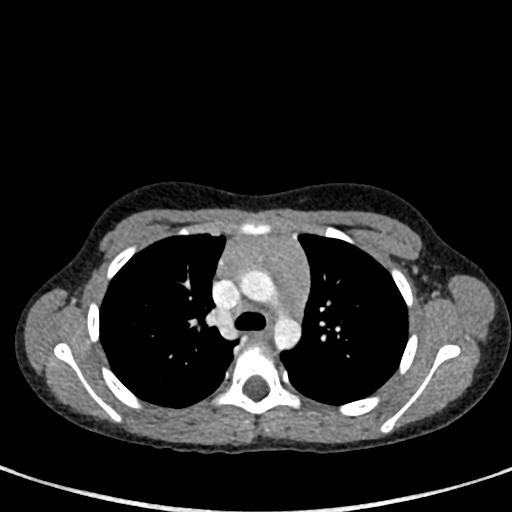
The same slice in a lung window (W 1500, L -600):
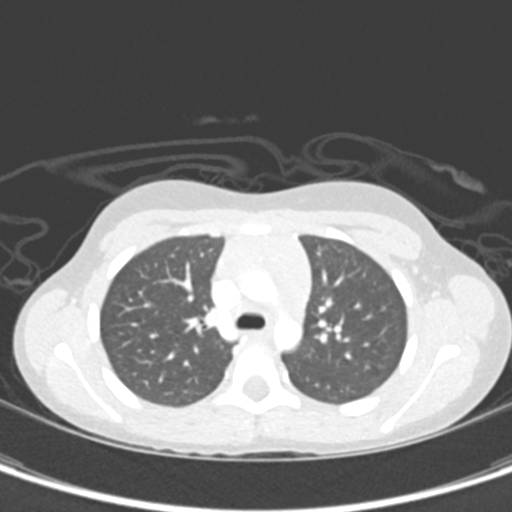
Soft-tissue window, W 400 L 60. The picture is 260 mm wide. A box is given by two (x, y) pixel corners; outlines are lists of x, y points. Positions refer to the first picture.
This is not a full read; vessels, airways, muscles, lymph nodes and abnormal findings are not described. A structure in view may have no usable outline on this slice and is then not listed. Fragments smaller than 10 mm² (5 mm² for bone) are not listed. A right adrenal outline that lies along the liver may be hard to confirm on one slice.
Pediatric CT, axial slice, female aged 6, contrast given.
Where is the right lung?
Outline (201, 234) (223, 238) (223, 247) (211, 277) (213, 306) (203, 321) (209, 328) (214, 327) (225, 340) (234, 342) (232, 357) (220, 383) (208, 395) (181, 407) (160, 405) (135, 394) (114, 372) (100, 339) (100, 310) (113, 278) (132, 257) (167, 238) with a hole (193, 317) (198, 319) (198, 329) (189, 326) (188, 320); about 43.5 cm² on this slice.
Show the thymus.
Outline (250, 234) (287, 236) (302, 248) (309, 270) (309, 288) (299, 320) (294, 317) (272, 275) (265, 268) (252, 266) (237, 280) (219, 275) (224, 263) (223, 254) (227, 241) (234, 236); about 10.8 cm² on this slice.
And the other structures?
Spinal canal: (243, 376)-(268, 400)
Left lung: outline (302, 236) (340, 240) (366, 254) (389, 275) (405, 305) (407, 335) (397, 366) (370, 393) (344, 403) (328, 403) (303, 393) (290, 380) (282, 360) (282, 354) (292, 352) (302, 339) (306, 306) (312, 291) (312, 270) (300, 240) with a hole (328, 297) (332, 304) (320, 314) (317, 308) with a hole (320, 319) (331, 327) (342, 319) (342, 337) (337, 340) (333, 331) (328, 332) (328, 340) (323, 344) (315, 336) (324, 330) (317, 325); about 35.8 cm² on this slice
Esophagus: (260, 327)-(272, 340)
Skeleton: outline (60, 343) (64, 343) (68, 346) (72, 357) (84, 380) (93, 392) (120, 417) (118, 421) (115, 420) (94, 399) (80, 379) (77, 372) (67, 362) (56, 356) (54, 353) (54, 348); (87, 304)-(98, 341); outline (104, 368) (111, 372) (134, 396) (138, 404) (138, 407) (129, 406) (114, 394) (104, 378); (107, 248)-(134, 277); outline (254, 347) (259, 348) (261, 354) (271, 362) (277, 372) (281, 387) (298, 400) (299, 403) (296, 407) (287, 404) (278, 404) (263, 412) (253, 413) (232, 403) (218, 402) (233, 383) (233, 375) (238, 358) (245, 351) with a hole (255, 373) (261, 375) (270, 387) (270, 393) (257, 403) (253, 402) (241, 392) (241, 387) (245, 380); (242, 224)-(269, 233); (325, 228)-(347, 239); (341, 398)-(378, 415); outline (445, 345) (456, 345) (460, 349) (460, 351) (457, 355) (445, 359) (437, 366) (419, 395) (398, 417) (392, 427) (388, 431) (382, 431) (381, 427) (394, 416) (419, 389) (429, 374) (434, 364) (437, 353); (392, 270)-(412, 305); (400, 335)-(417, 373)
Outer skin contour: outline (166, 181) (192, 182) (246, 194) (350, 182) (376, 186) (396, 194) (416, 208) (445, 241) (475, 263) (510, 306) (510, 357) (480, 400) (449, 425) (402, 445) (361, 453) (183, 453) (112, 439) (71, 423) (39, 398) (20, 369) (15, 350) (20, 315) (34, 293) (74, 256) (97, 219) (113, 202) (136, 188)